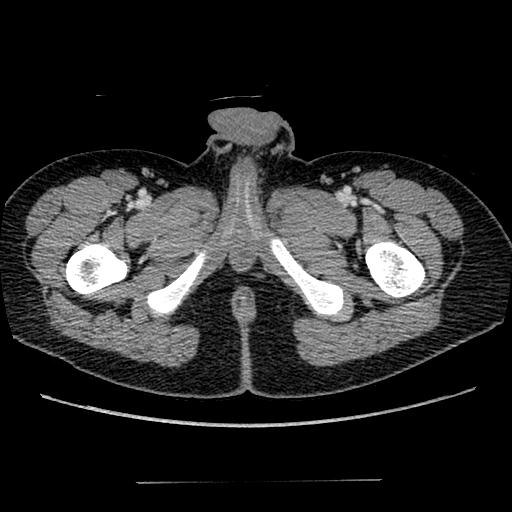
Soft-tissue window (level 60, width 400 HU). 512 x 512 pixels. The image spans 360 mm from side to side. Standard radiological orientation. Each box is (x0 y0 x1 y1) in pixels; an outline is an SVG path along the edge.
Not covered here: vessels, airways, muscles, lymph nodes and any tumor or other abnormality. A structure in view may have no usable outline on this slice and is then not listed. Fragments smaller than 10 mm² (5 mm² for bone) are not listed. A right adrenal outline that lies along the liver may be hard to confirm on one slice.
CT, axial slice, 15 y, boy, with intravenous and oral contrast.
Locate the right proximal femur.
Outline M91 245L101 246L110 251L125 265L126 273L117 281L94 291L83 293L75 290L68 283L66 265L75 253Z; 10.4 cm².
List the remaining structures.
- Rectum: outline M246 303L252 307L255 314V320L250 327L242 326L236 318V311L238 307Z; 1.9 cm²
- Left proximal femur: outline M382 242L392 243L407 250L421 265L423 279L410 293L403 296H395L386 292L370 272L365 260L366 254L371 246Z; 11.4 cm²
- Other bones: outline M201 253L203 254V261L201 263V266L188 290L180 298L179 303L168 312H155L156 311L147 302V297L152 292L165 288L176 280Z; outline M274 239H278L282 243L293 259L306 273L317 280L331 283L341 289L343 303L336 313H318L312 305L307 302L308 300L301 288L274 254L271 247Z
- Skin surface: outline M240 105L280 116L290 127L295 150L303 158H318L350 150L387 152L432 164L466 185L510 235V295L498 324L392 379L340 395L293 401H276L253 395L204 401L137 393L90 377L22 343L12 331L1 296V216L12 193L47 164L83 152L129 148L155 152L184 162L192 160L208 141L212 113L219 108Z